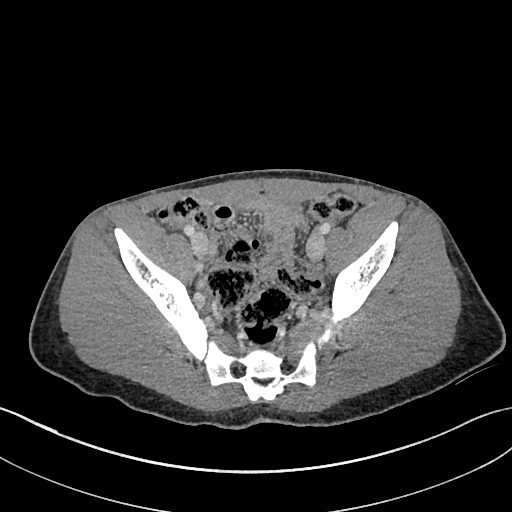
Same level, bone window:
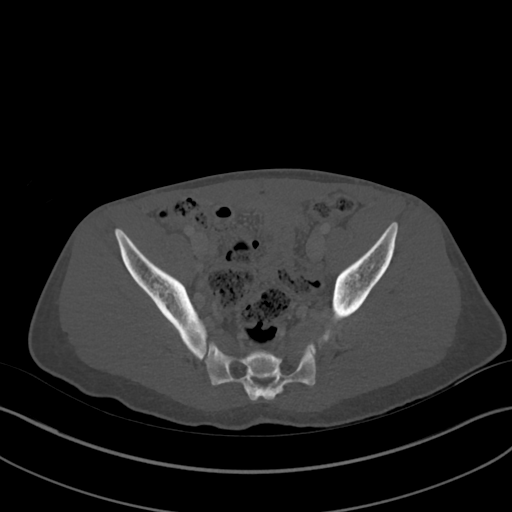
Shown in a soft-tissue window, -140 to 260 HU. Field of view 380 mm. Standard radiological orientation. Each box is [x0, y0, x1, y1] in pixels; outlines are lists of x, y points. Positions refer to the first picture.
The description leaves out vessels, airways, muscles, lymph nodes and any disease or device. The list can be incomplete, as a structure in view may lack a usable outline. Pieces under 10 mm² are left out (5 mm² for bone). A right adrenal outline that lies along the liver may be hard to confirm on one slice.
Axial CT image, boy, 15 years old, with contrast.
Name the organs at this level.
Large bowel and small bowel.
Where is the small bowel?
Outline 256,194 301,207 307,224 304,229 295,233 294,260 291,263 277,263 273,276 267,280 258,276 258,262 264,252 262,240 232,224 215,227 209,211 214,204 230,204; area 22.8 cm².
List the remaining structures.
Large bowel: [155, 195, 209, 230]; outline 227,226 260,240 263,251 257,259 256,269 261,281 271,280 279,264 290,265 300,256 323,265 324,289 294,308 281,339 275,345 253,347 243,343 206,290 206,272 219,252 218,232; [307, 192, 358, 223]; area 58.6 cm²
Bone: outline 116,228 120,228 148,259 184,285 205,326 206,344 213,342 225,355 235,358 229,364 233,378 239,379 246,374 247,366 239,360 256,350 281,358 279,370 288,376 296,370 305,348 312,343 315,348 314,384 292,381 285,384 273,399 260,396 256,400 249,398 241,382 213,385 206,357 200,360 186,347 177,331 130,275 120,254 114,233 with a hole 253,377 272,377 273,380 261,386 253,381; [318, 329, 330, 342]; outline 394,221 397,223 398,229 392,258 387,269 370,290 363,303 353,313 334,323 332,320 332,296 336,278 342,270 364,254
Body surface (skin): outline 283,168 358,178 409,194 433,210 446,226 501,321 505,339 499,354 464,379 379,415 333,427 258,423 239,429 185,425 144,413 111,397 86,393 36,362 29,345 36,306 66,243 89,214 111,202 173,184 232,172